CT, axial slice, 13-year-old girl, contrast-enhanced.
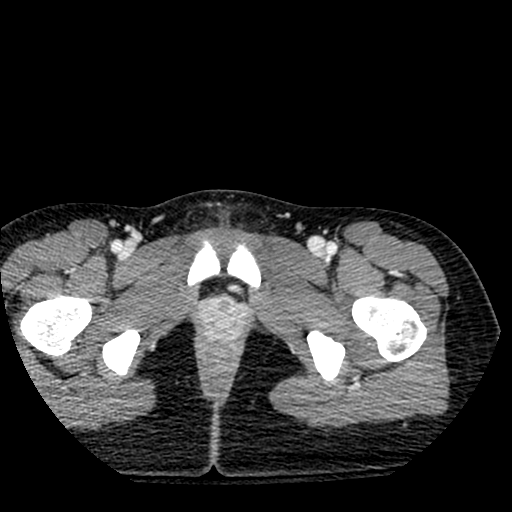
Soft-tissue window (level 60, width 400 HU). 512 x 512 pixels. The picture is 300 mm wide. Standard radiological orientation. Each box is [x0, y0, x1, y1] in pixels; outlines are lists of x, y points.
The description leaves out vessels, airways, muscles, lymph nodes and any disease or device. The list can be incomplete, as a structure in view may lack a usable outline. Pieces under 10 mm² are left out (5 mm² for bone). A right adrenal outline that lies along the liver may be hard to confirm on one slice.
On this slice:
[{"structure": "right proximal femur", "location": ["outline 63,297 76,297 87,301 91,307 91,319 70,341 70,348 66,353 53,355 32,345 23,334 20,324 29,309 35,304 44,300"]},
{"structure": "left proximal femur", "location": ["outline 362,297 399,300 413,308 425,326 426,335 422,344 412,355 401,361 392,362 379,353 377,340 361,329 352,317 352,306 357,299"]},
{"structure": "other bones", "location": ["[102, 329, 140, 375]", "outline 204,241 207,241 215,252 219,262 219,271 216,274 210,275 192,285 189,285 187,282 187,277 190,267 197,253 204,246", "[227, 245, 260, 288]", "[307, 330, 345, 382]"]},
{"structure": "skin surface", "location": ["outline 207,189 247,190 305,206 363,206 394,210 432,224 464,252 489,297 497,317 499,334 485,369 467,400 445,428 406,463 387,475 360,479 269,484 141,483 97,457 48,406 20,356 6,314 0,282 3,226 27,212 53,204 101,202 143,207"]}]